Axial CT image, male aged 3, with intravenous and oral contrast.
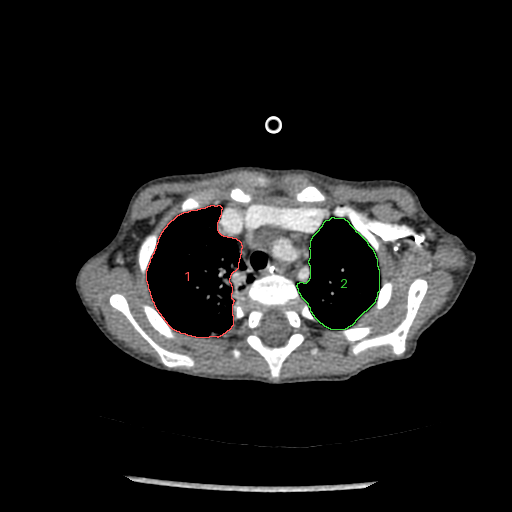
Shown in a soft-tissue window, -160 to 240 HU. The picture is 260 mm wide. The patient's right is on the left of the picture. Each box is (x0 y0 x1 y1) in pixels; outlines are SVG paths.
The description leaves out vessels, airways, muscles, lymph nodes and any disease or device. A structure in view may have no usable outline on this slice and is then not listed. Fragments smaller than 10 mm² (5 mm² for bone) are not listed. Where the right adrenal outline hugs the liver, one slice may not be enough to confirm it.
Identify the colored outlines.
1: right lung
2: left lung
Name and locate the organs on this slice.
| Organ or tissue | Where |
|---|---|
| Right lung | outline M210 205L222 207L218 231L239 240L242 248L238 268L229 279L234 300L233 325L218 337H195L172 329L158 312L148 289L146 270L167 224L183 212Z |
| Spinal canal | (260 310 289 344) |
| Esophagus | (265 262 285 273) |
| Left lung | outline M331 217L344 218L367 241L375 253L379 269V291L375 302L345 329H330L320 323L296 286L309 279L310 240L323 222Z |
| Skeleton | outline M114 294H119L125 299L128 305L129 312L134 321L156 345L173 354L186 356L192 361L193 364L171 366L166 365L156 349L135 328L129 319L120 310L115 308L110 303V298Z; (139 237 155 269); (145 307 170 337); (182 198 197 209); (231 189 249 202); (238 309 242 316); (248 312 261 327); outline M294 334H300L302 337V341L284 358L279 367L277 375H272L270 364L268 361L248 343V337L255 336L259 339L261 345L265 349L271 351L274 349L284 348L289 343L290 338Z; (249 275 297 304); (286 311 299 327); (297 187 323 201); (302 307 311 318); (346 327 368 341); outline M354 218H357L358 221L373 237L377 244L376 246H374L368 241L367 238L354 226L352 222Z; outline M418 279L424 280L427 284V287L415 316L405 335L403 351L400 353H396L394 351V347L388 342L369 346L360 350L357 353H354V348L361 342L390 334L401 325L405 320L408 312L407 305L409 289L411 285Z; (378 284 391 308) |
| Outer skin contour | outline M235 167L302 169L343 179L389 180L403 184L415 194L426 211L469 250L472 266L463 288L450 308L426 330L408 355L340 380L265 383L213 379L160 369L136 359L116 346L84 307L77 288L82 267L113 237L131 199L146 183L165 176Z |